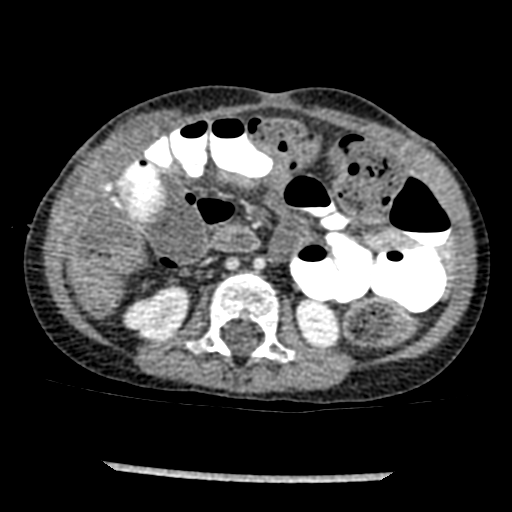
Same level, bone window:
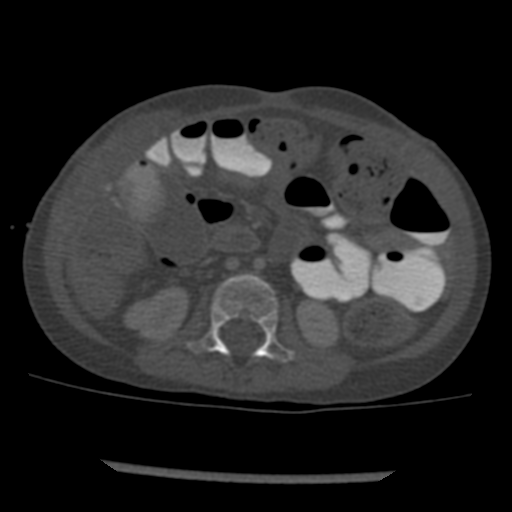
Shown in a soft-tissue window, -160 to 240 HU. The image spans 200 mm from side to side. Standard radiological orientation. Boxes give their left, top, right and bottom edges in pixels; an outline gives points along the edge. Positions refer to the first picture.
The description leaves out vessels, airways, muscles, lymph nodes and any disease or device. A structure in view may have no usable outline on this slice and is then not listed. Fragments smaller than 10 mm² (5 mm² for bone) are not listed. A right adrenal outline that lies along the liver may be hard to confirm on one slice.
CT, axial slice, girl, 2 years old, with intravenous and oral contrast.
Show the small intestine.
Outline (205, 116) (241, 118) (243, 135) (252, 148) (268, 158) (287, 178) (306, 173) (320, 177) (337, 209) (361, 224) (384, 223) (407, 178) (411, 174) (419, 176) (450, 214) (458, 239) (460, 257) (448, 295) (421, 312) (372, 288) (346, 302) (312, 297) (300, 288) (287, 262) (274, 263) (268, 258) (266, 246) (276, 226) (277, 214) (261, 203) (263, 191) (256, 187) (242, 194) (227, 189) (223, 184) (219, 192) (235, 203) (237, 216) (253, 230) (259, 247) (244, 251) (207, 251) (186, 271) (169, 272) (159, 261) (145, 232) (117, 208) (109, 190) (117, 175) (144, 148) (177, 126).
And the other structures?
Large intestine: outline (103, 196) (110, 200) (123, 219) (140, 232) (144, 256) (138, 268) (125, 276) (125, 291) (116, 309) (94, 319) (83, 314) (72, 299) (65, 260) (80, 225); outline (251, 114) (265, 117) (290, 117) (306, 125) (315, 131) (321, 139) (321, 149) (318, 156) (304, 169) (294, 175) (290, 174) (249, 141) (245, 121); outline (349, 131) (364, 134) (395, 151) (406, 169) (406, 176) (389, 204) (386, 217) (377, 223) (365, 222) (347, 213) (338, 204) (330, 188) (334, 178) (329, 158) (330, 147) (338, 137); outline (367, 298) (382, 298) (397, 304) (417, 320) (418, 329) (410, 338) (388, 349) (369, 350) (350, 344) (342, 334) (344, 314) (354, 303)
Right kidney: outline (171, 287) (182, 288) (188, 295) (187, 309) (180, 324) (173, 332) (160, 339) (147, 339) (139, 336) (128, 322) (129, 314) (146, 297)
Left kidney: outline (303, 299) (317, 300) (328, 307) (334, 314) (337, 320) (339, 335) (337, 341) (332, 346) (317, 347) (310, 344) (303, 337) (296, 318) (296, 308) (299, 302)
Bones: outline (247, 273) (258, 276) (274, 291) (273, 295) (277, 302) (274, 335) (279, 343) (293, 351) (292, 359) (281, 361) (265, 356) (256, 357) (253, 353) (264, 342) (266, 335) (262, 327) (249, 316) (245, 319) (231, 317) (219, 327) (218, 336) (229, 350) (228, 355) (207, 350) (196, 355) (187, 347) (187, 342) (199, 341) (209, 331) (211, 306) (220, 285) (230, 277)
Skin surface: outline (196, 86) (241, 86) (257, 90) (335, 88) (350, 92) (376, 104) (424, 136) (453, 163) (467, 183) (483, 218) (489, 242) (489, 283) (471, 336) (438, 375) (405, 393) (359, 403) (312, 405) (238, 401) (156, 391) (113, 381) (85, 369) (52, 342) (36, 318) (24, 279) (26, 236) (40, 201) (70, 157) (111, 118) (155, 96)